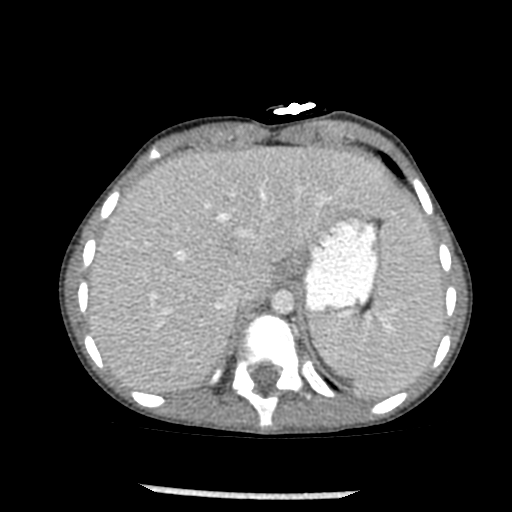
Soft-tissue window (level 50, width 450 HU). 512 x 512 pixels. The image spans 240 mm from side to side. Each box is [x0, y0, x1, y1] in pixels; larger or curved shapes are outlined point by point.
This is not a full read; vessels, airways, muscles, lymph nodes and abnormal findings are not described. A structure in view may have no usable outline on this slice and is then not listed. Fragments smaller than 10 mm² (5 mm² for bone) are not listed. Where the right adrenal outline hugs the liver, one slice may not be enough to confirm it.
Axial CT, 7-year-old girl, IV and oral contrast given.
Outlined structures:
- Spinal canal: [251, 362, 280, 389]
- Left lung: [383, 156, 399, 174]
- Esophagus: [276, 255, 304, 281]
- Liver: outline 259,148 332,150 370,164 391,179 411,200 432,231 438,255 435,256 410,229 394,219 368,211 341,211 316,229 301,250 288,253 276,262 261,294 238,305 225,345 203,380 191,387 167,392 143,391 121,383 108,370 88,319 92,267 118,202 137,180 180,156
- Spleen: outline 387,220 408,231 436,262 442,287 442,328 429,363 414,381 390,395 367,397 358,394 354,382 340,375 322,357 309,329 309,317 312,314 367,313 373,308 381,262 381,225
- Stomach: outline 354,213 373,218 378,226 378,269 371,293 365,303 357,308 308,311 304,305 302,277 309,243 318,232 343,214
- Bones: [78, 282, 88, 311]; [83, 239, 95, 266]; [85, 335, 102, 367]; [101, 192, 119, 218]; [132, 391, 163, 407]; outline 264,315 277,317 288,325 293,337 293,346 298,361 297,373 301,381 297,390 279,389 276,383 283,369 281,366 267,359 249,363 246,366 254,384 252,392 264,399 269,397 277,399 271,413 271,423 267,425 260,424 257,409 233,387 238,364 248,359 249,351 245,345 248,333 246,330 256,318; outline 307,361 311,362 315,372 333,393 332,396 326,396 319,393 311,386 302,372 303,365; [372, 393, 406, 413]; [413, 179, 432, 214]; [433, 335, 450, 367]; [439, 244, 451, 271]; [445, 287, 456, 315]
- Skin surface: outline 328,110 367,118 401,142 437,200 462,251 471,280 471,314 463,343 443,380 419,404 386,423 281,439 175,425 142,415 117,401 96,383 81,363 60,309 59,277 64,255 92,205 146,142 176,124 212,116 237,116 275,124 313,118